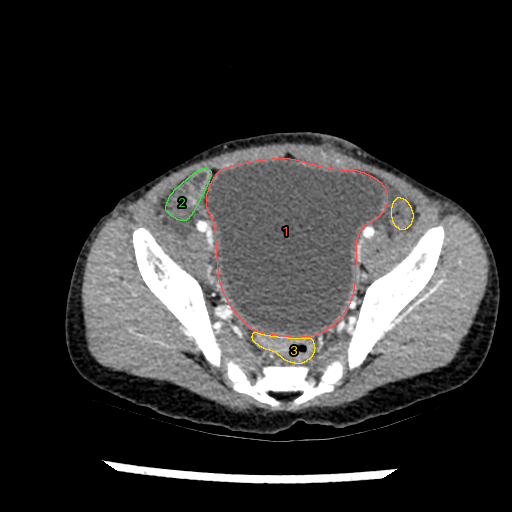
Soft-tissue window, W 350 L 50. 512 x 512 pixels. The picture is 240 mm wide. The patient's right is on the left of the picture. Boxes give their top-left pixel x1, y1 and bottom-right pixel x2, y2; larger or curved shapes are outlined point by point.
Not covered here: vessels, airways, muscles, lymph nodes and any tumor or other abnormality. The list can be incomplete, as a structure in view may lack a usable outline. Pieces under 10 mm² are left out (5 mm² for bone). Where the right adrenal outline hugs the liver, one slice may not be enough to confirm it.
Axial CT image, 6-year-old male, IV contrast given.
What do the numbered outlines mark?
1: bladder
2: small bowel
3: large bowel
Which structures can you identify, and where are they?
- Small bowel: outline [202, 168, 209, 169, 211, 171, 211, 176, 199, 202, 189, 218, 186, 220, 176, 219, 165, 210, 165, 205, 169, 195, 190, 175]; area 3.1 cm²
- Bladder: outline [272, 158, 289, 158, 334, 169, 364, 172, 381, 182, 387, 192, 384, 211, 358, 234, 355, 284, 347, 309, 332, 326, 315, 335, 291, 337, 251, 329, 231, 308, 219, 282, 214, 225, 206, 207, 208, 187, 215, 174, 223, 168]; area 53.3 cm²
- Large bowel: outline [253, 332, 278, 337, 311, 338, 314, 343, 314, 352, 309, 359, 302, 363, 290, 362, 283, 359, 274, 351, 265, 349, 255, 343, 251, 337]; x1=391 y1=197 x2=413 y2=229; area 4.0 cm²
- Bone: outline [139, 228, 148, 231, 162, 251, 198, 283, 210, 327, 220, 351, 218, 365, 205, 356, 197, 338, 143, 280, 133, 245, 133, 233]; outline [230, 362, 242, 371, 251, 386, 254, 386, 259, 379, 265, 377, 264, 369, 268, 367, 306, 368, 307, 371, 303, 379, 312, 384, 314, 388, 319, 385, 325, 371, 333, 363, 338, 362, 341, 365, 342, 373, 332, 384, 333, 388, 330, 391, 315, 395, 298, 404, 295, 400, 303, 394, 304, 392, 301, 389, 268, 389, 265, 393, 278, 403, 272, 405, 261, 402, 234, 388, 234, 382, 228, 375, 228, 364]; outline [439, 226, 443, 229, 444, 238, 431, 277, 398, 312, 362, 361, 350, 367, 348, 349, 367, 289, 401, 263, 429, 229]
- Body surface (skin): outline [279, 132, 316, 132, 347, 140, 450, 198, 474, 218, 493, 253, 499, 283, 495, 328, 479, 368, 449, 392, 376, 419, 340, 428, 302, 425, 274, 434, 243, 433, 175, 419, 120, 399, 90, 383, 70, 357, 65, 313, 76, 261, 96, 224, 125, 196, 184, 160, 223, 142]